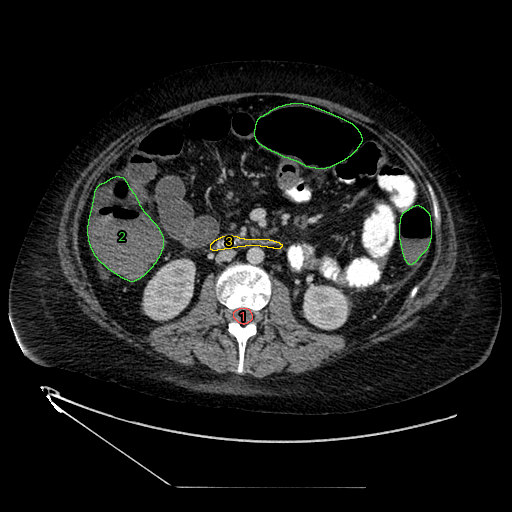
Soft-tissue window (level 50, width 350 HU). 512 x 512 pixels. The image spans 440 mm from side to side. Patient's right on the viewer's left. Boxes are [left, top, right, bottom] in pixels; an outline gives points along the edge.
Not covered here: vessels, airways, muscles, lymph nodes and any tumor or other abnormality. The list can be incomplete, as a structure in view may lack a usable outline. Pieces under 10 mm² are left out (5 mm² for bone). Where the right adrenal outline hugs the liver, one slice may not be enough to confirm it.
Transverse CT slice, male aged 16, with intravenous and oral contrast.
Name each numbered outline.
1: spinal canal
2: large intestine
3: duodenum
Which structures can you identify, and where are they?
- Spinal canal: outline 239,308 249,309 252,314 252,319 244,324 238,322 233,317 233,312
- Duodenum: outline 226,235 237,236 245,239 269,239 279,242 282,244 282,246 280,248 273,248 259,245 246,245 217,250 210,249 210,244 214,240
- Small intestine: outline 164,123 171,123 179,127 184,138 183,149 179,155 161,159 157,163 157,173 146,186 145,192 142,195 138,195 125,170 129,153 134,143 145,132; outline 169,175 177,176 183,181 185,188 184,198 192,206 193,215 208,215 220,226 220,231 216,237 202,247 191,248 181,244 170,236 162,225 153,196 157,183 163,177; outline 210,104 221,104 231,112 244,110 252,113 254,115 252,136 248,139 244,139 234,133 230,133 224,139 212,143 206,143 195,138 187,124 187,119 193,111; outline 280,159 295,163 313,174 319,175 320,180 312,190 311,201 306,203 294,203 282,194 275,178 276,167; outline 371,139 379,142 388,156 412,175 418,189 416,201 395,216 393,248 378,282 366,289 353,290 314,273 292,270 285,253 291,242 306,242 319,255 331,255 342,265 366,251 362,243 363,223 373,201 383,194 372,177 343,184 334,178 333,171
- Large intestine: outline 115,176 125,179 163,236 163,247 156,262 134,281 120,277 101,263 88,241 87,225 94,191 99,184; outline 290,103 308,104 352,123 361,134 361,143 350,156 326,168 305,166 259,144 254,136 257,119 278,106; outline 415,205 423,207 430,215 431,238 427,249 415,262 408,264 404,259 400,244 399,223 402,213
- Right kidney: outline 181,258 188,258 195,265 193,293 190,300 179,313 168,320 159,321 148,317 144,313 142,306 142,297 146,286 165,264
- Left kidney: outline 319,285 336,288 346,299 346,319 342,325 334,329 322,329 309,321 304,315 303,302 305,292 307,289
- Bones: outline 239,264 248,264 259,268 268,276 271,292 265,305 258,310 253,310 248,307 243,309 237,307 231,310 220,302 216,296 216,284 219,275 229,266; outline 232,322 238,323 243,328 250,323 253,323 256,327 256,332 246,340 243,352 243,366 242,371 240,372 237,370 240,358 239,344 236,337 228,331 228,325; [434, 203, 438, 217]
- Skin surface: outline 233,60 307,62 353,74 391,94 427,127 453,163 475,204 499,273 499,328 489,355 479,366 448,385 410,401 356,413 301,417 165,401 81,373 41,366 23,353 8,315 10,281 32,217 66,157 102,117 141,88 188,68